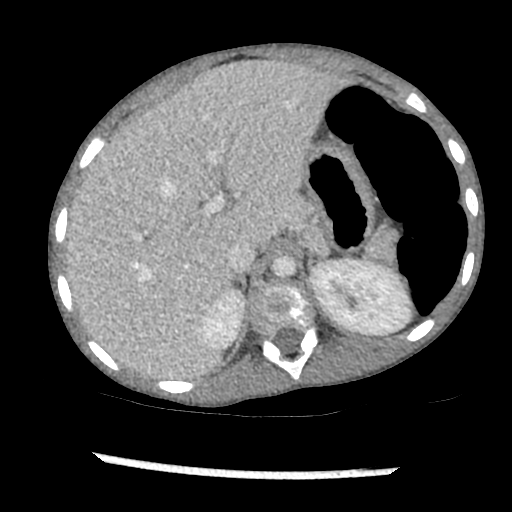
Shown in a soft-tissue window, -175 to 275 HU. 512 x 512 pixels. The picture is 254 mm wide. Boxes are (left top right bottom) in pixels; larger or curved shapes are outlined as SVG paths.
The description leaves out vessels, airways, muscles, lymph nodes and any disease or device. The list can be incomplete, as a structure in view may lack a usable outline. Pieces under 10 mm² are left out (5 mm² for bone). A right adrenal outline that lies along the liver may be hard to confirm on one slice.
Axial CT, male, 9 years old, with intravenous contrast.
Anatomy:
The liver is at outline M252 59L288 62L352 80L335 88L326 97L302 160L301 183L314 215L300 227L276 235L265 243L198 312L194 322L197 341L209 351L223 353V359L215 369L198 377L173 380L138 375L102 348L88 333L80 317L65 260L74 198L96 156L125 119L171 94L200 72Z. Right kidney: outline M228 288L238 289L244 297L241 325L235 340L228 347L221 350H213L201 342L196 333V325L200 314L210 301Z. Right adrenal gland at (235 274 246 291). The spinal canal is at outline M283 327H294L298 329L301 334V342L299 346L293 351H283L278 348L274 342V334L278 329Z. Pancreas at outline M309 225H316L321 229L330 251L328 257H319L304 238L302 232Z; outline M380 222H385L391 225L396 228L400 233L393 246L392 258L389 263H381L372 260L364 256L362 253V250L366 242Z. Stomach: outline M322 141L333 142L347 154L363 177L373 200V227L361 247L354 252L342 253L332 246L306 191L304 163L310 149Z. Left adrenal gland at (306 249 318 270). The left kidney is at outline M334 258H359L382 264L396 272L411 301L413 314L410 321L399 331L379 337L355 333L333 321L316 299L311 273L320 262Z. Large intestine at outline M351 85L377 90L424 116L447 146L461 180L468 226L465 254L453 290L428 317L417 313L396 263L395 249L402 230L382 211L359 164L324 121L332 95Z. The bones are at (55 208 67 241); (57 276 72 309); (80 138 104 167); (88 341 117 369); (158 380 192 393); outline M311 328L314 331L315 338L317 341L304 362L299 376L296 379L288 371L264 355V342L268 341L279 350V359L281 361L293 362L297 360L304 354L301 348V342L306 331Z; (288 288 306 319); (406 93 425 111); (407 320 433 340); (448 140 464 163); (461 253 474 284); (465 188 478 215). The skin surface is at outline M266 43L314 44L361 56L413 85L455 129L470 154L482 197V249L475 282L458 313L435 339L403 361L373 375L224 407H192L137 393L98 369L79 349L62 319L48 270V231L56 196L83 140L100 119L133 89L189 58Z.